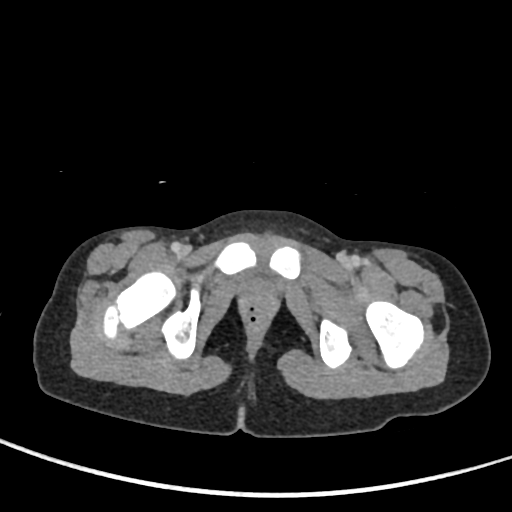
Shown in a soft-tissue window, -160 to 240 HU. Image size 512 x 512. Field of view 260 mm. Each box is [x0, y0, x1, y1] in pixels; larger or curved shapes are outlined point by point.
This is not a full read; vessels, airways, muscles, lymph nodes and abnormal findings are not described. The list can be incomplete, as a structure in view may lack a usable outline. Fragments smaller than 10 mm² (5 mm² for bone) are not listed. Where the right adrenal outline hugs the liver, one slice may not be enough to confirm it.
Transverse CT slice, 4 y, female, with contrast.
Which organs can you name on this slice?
Right proximal femur, rectum, uterus and cervix, urinary bladder and left proximal femur.
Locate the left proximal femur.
Outline 378,301 388,302 402,311 417,317 422,325 423,339 421,343 407,361 399,367 393,368 386,363 382,349 366,319 368,306; 6.6 cm².
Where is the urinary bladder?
At [254, 269, 270, 280].
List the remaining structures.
- Right proximal femur: outline 154,271 166,275 174,285 176,291 171,302 161,311 131,329 127,329 120,324 117,328 116,336 112,339 108,338 103,331 103,319 107,307 117,299 121,291 131,286 142,275; 7.1 cm²
- Rectum: [246, 314, 265, 328]
- Uterus and cervix: [247, 306, 259, 313]
- Other bones: outline 192,290 197,292 200,304 196,324 195,344 192,352 186,358 178,358 169,350 162,327 166,320 176,312 184,312 187,309 190,303; [216, 242, 255, 274]; [270, 246, 299, 278]; [320, 320, 351, 368]
- Skin surface: outline 240,210 292,212 346,238 413,245 447,259 467,282 485,323 490,360 481,383 463,401 434,415 399,419 366,433 290,441 269,441 241,434 201,435 151,427 70,405 41,388 33,361 36,325 63,264 81,243 116,228 187,228